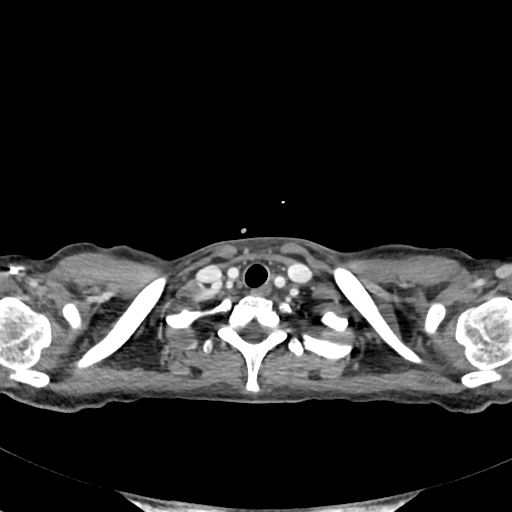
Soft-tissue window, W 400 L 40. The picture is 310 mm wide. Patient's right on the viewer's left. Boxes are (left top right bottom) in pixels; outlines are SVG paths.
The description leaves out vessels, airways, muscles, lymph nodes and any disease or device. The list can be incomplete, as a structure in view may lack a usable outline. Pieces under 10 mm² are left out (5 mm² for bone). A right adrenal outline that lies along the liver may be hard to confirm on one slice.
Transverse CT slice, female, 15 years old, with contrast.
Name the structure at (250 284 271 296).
Esophagus.
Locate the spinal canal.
Outline M249 323H256L265 330V337L261 341L250 342L242 337L241 330Z.
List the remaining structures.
- Bones: outline M5 297L17 298L33 312L44 316L49 322L50 342L40 350L35 363L27 368L45 374L48 377L45 385L35 386L17 380L10 376L16 371L1 363L0 305L1 299Z; outline M67 304H72L77 310L80 320L79 325L77 327H73L64 316L63 309Z; outline M160 278L164 279V284L159 297L130 336L110 354L89 365L80 367L78 365L80 360L113 329L138 294L153 281Z; outline M183 310L199 312L201 314L196 317L186 327L174 328L169 325L166 321V318L168 316L179 314Z; (204 340 211 354); (209 299 230 313); outline M248 296L270 301L271 310L279 319L276 325L271 327L260 323L254 315L243 325H238L232 329L240 338L249 344H259L276 330L286 334L285 338L270 348L261 359L256 375L258 387L256 391L247 388L248 369L243 354L218 335V331L221 328L230 325L229 320L234 307Z; (280 303 290 311); (289 339 303 355); outline M305 335L318 340H325L333 344L348 345L350 349L345 355L341 357L328 358L308 349L304 343Z; outline M327 312H332L337 317L344 318L347 321V325L342 331L336 330L322 320V318Z; outline M338 268L347 270L357 279L394 335L417 356L419 361H412L399 353L377 332L347 298L335 278L334 272Z; outline M434 304H441L445 312L435 329L432 332H430L426 329V318L430 308Z; outline M496 297H505L510 300V359L492 368L499 375L498 379L470 387L462 382V378L466 374L481 370L467 358L465 346L455 337L458 319L464 312L475 309Z
- Skin surface: outline M261 236L300 238L344 251L405 244L452 248L478 258L510 256V403L462 413L430 404L387 401L316 399L290 403H240L147 398L83 411L61 412L34 407L1 395V255L43 258L71 244L93 243L130 246L158 256L174 257L225 240Z